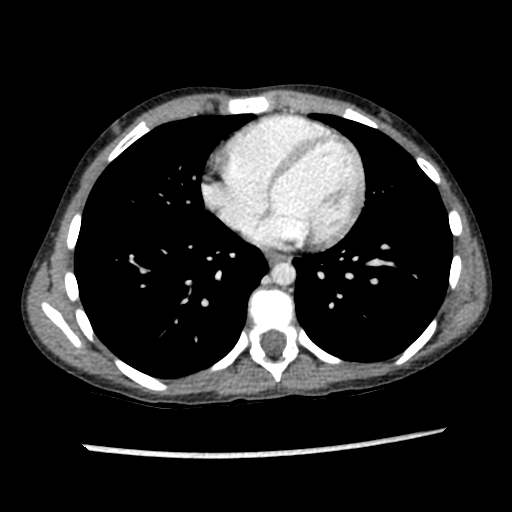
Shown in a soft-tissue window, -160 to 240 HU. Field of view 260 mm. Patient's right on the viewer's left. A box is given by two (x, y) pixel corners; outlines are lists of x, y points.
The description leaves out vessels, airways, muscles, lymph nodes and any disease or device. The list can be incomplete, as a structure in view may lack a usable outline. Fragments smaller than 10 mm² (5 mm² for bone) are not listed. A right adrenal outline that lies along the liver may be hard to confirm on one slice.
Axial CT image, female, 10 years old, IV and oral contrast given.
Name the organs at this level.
Spinal canal, right lung, left lung, heart and esophagus.
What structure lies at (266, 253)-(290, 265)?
Esophagus.
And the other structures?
- Spinal canal: (260, 332)-(286, 354)
- Right lung: outline (238, 114) (249, 114) (251, 118) (223, 137) (211, 150) (201, 171) (199, 191) (203, 208) (245, 243) (254, 246) (263, 256) (267, 270) (247, 298) (245, 319) (237, 340) (222, 357) (185, 375) (157, 377) (121, 359) (101, 340) (90, 322) (74, 271) (84, 208) (106, 168) (155, 128) (197, 116) with a hole (129, 253) (151, 271) (140, 274) (127, 261) with a hole (217, 269) (222, 270) (220, 282) (213, 278) with a hole (189, 278) (194, 282) (192, 294) (186, 304) (180, 305) (187, 292) (183, 281)
- Left lung: outline (319, 114) (357, 122) (390, 138) (435, 185) (447, 215) (451, 261) (443, 299) (425, 328) (403, 350) (385, 359) (354, 361) (329, 353) (309, 337) (296, 314) (297, 272) (294, 259) (318, 254) (336, 245) (350, 231) (366, 204) (366, 173) (358, 148) (338, 129) (316, 118) with a hole (376, 256) (391, 259) (400, 268) (364, 265) (365, 261)
- Heart: outline (269, 114) (292, 114) (321, 122) (347, 138) (359, 155) (364, 176) (361, 207) (348, 230) (325, 249) (289, 252) (257, 245) (240, 236) (206, 205) (202, 178) (212, 152) (233, 132)
- Bones: outline (44, 303) (48, 304) (61, 315) (68, 327) (78, 338) (78, 345) (75, 345) (45, 313) (42, 308) (42, 305); (65, 273)-(77, 299); (67, 216)-(80, 247); (76, 310)-(91, 338); outline (141, 122) (145, 124) (147, 131) (131, 142) (115, 157) (111, 159) (110, 154) (116, 146); outline (118, 361) (153, 378) (164, 386) (163, 389) (151, 389) (138, 383) (126, 375) (118, 367); outline (261, 290) (277, 290) (287, 295) (292, 306) (288, 325) (298, 334) (303, 331) (313, 344) (336, 358) (337, 361) (329, 362) (321, 359) (297, 338) (295, 340) (297, 353) (281, 371) (279, 379) (276, 380) (266, 368) (253, 358) (250, 353) (252, 344) (248, 339) (247, 344) (228, 365) (215, 368) (214, 366) (235, 347) (241, 335) (243, 333) (248, 337) (257, 325) (250, 309) (253, 296) with a hole (272, 327) (282, 331) (287, 338) (283, 352) (285, 359) (274, 364) (263, 359) (264, 354) (259, 345) (259, 335); (229, 98)-(267, 111); (344, 109)-(375, 126); outline (432, 322) (435, 323) (435, 328) (430, 337) (411, 356) (403, 362) (398, 363) (398, 360) (406, 350); (418, 158)-(439, 181); (449, 212)-(461, 234); (450, 256)-(461, 286)
- Skin surface: outline (279, 84) (329, 86) (361, 96) (401, 118) (436, 151) (475, 216) (489, 261) (491, 299) (478, 328) (447, 355) (397, 383) (320, 398) (286, 397) (205, 407) (145, 404) (90, 385) (52, 363) (38, 349) (25, 327) (21, 312) (22, 291) (64, 190) (88, 148) (120, 116) (158, 94) (195, 86) (252, 88)